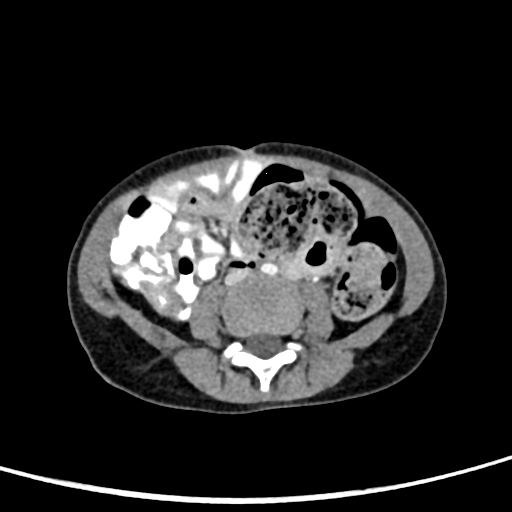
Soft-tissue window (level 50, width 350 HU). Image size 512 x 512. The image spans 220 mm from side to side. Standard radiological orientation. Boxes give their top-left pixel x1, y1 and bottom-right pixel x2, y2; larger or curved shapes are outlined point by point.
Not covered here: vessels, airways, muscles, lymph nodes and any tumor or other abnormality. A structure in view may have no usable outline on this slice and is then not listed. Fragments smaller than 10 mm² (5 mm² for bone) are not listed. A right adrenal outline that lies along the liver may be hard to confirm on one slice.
Axial CT image, 3-year-old boy, with contrast.
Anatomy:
Large bowel: outline [141, 193, 145, 193, 152, 203, 166, 209, 172, 219, 158, 248, 143, 250, 137, 263, 152, 274, 162, 275, 174, 299, 180, 305, 190, 308, 189, 316, 183, 321, 174, 321, 158, 313, 141, 293, 123, 287, 112, 270, 109, 251, 114, 230, 128, 203]; x1=223 y1=257 x2=257 y2=271; outline [275, 161, 346, 181, 366, 204, 382, 213, 393, 226, 398, 240, 398, 278, 385, 305, 373, 315, 347, 321, 335, 314, 332, 298, 344, 250, 321, 233, 314, 233, 299, 252, 269, 260, 250, 254, 236, 241, 233, 234, 236, 213, 260, 170]
Small bowel: outline [236, 157, 267, 160, 253, 177, 231, 223, 234, 241, 251, 257, 222, 257, 217, 262, 215, 277, 201, 287, 191, 304, 185, 305, 174, 296, 163, 273, 151, 272, 139, 261, 143, 252, 153, 253, 160, 248, 174, 219, 170, 210, 148, 197, 149, 191, 162, 180, 203, 170, 223, 169]; outline [315, 234, 320, 234, 341, 248, 342, 257, 339, 264, 332, 271, 322, 277, 313, 276, 302, 279, 288, 279, 283, 277, 278, 272, 280, 261, 298, 255]
Bone: outline [234, 343, 238, 343, 241, 346, 241, 351, 263, 360, 272, 358, 280, 352, 288, 349, 288, 344, 290, 343, 296, 344, 300, 347, 299, 349, 294, 350, 296, 356, 291, 362, 284, 363, 277, 369, 269, 381, 267, 390, 263, 391, 261, 389, 260, 379, 248, 366, 237, 365, 232, 362, 232, 358, 230, 356, 227, 357, 225, 355, 224, 353, 227, 348]
Body surface (skin): outline [268, 142, 309, 145, 344, 156, 387, 182, 418, 212, 437, 245, 446, 279, 445, 310, 429, 351, 412, 372, 380, 391, 332, 403, 251, 413, 218, 414, 165, 407, 113, 386, 97, 372, 86, 355, 68, 306, 68, 263, 86, 217, 120, 180, 160, 156, 193, 146, 244, 146]